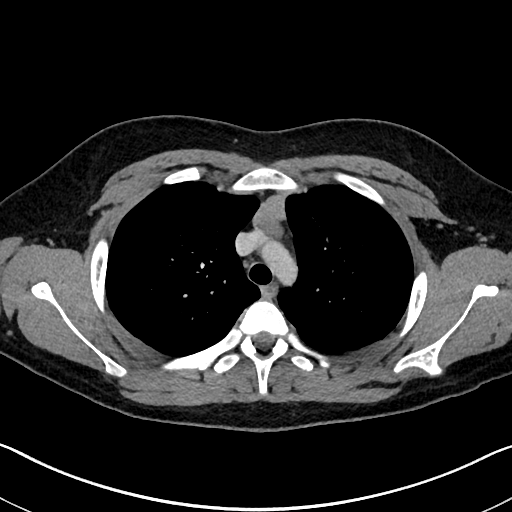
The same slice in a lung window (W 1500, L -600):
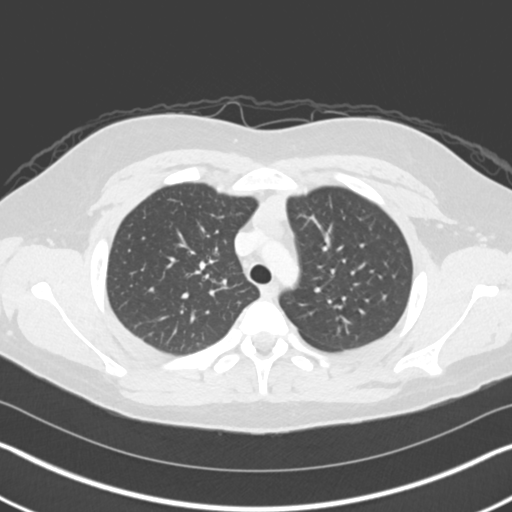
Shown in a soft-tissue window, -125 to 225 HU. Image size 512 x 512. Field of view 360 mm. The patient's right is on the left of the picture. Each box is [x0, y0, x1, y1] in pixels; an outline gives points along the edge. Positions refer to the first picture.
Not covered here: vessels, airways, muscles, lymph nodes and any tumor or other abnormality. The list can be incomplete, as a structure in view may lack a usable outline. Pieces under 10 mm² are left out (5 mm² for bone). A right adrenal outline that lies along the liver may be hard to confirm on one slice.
CT, axial slice, 13 y, male, contrast given.
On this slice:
Right lung: outline 183,182 204,182 218,192 256,199 257,208 235,235 233,246 245,277 257,287 259,296 241,311 218,341 186,355 173,355 149,345 120,322 108,301 106,272 112,242 124,217 159,188
Thymus: outline 275,194 281,195 284,199 283,205 285,211 285,219 281,222 281,225 283,227 283,235 279,239 265,235 261,229 257,228 252,223 252,219 260,205 268,197
Spinal canal: outline 261,331 265,331 271,334 273,337 273,344 269,349 260,350 254,346 254,338 256,334
Esophagus: outline 272,282 275,282 277,284 276,295 271,298 264,297 262,295 260,286 266,286
Left lung: outline 320,186 342,186 376,204 401,231 413,266 407,304 397,322 382,337 336,353 309,345 278,302 280,293 292,288 300,275 286,201 290,196 307,194 with a hole 326,234 330,239 330,245 324,251 322,248 326,244
Bones: outline 40,282 45,282 49,286 54,299 72,325 97,350 125,370 125,372 122,375 119,375 115,372 107,371 106,365 102,358 74,332 66,323 59,310 49,300 38,298 32,293 32,287; outline 101,241 104,242 107,246 107,259 103,284 102,310 98,306 94,298 90,278 92,256 94,250; outline 191,168 195,168 197,170 199,176 196,179 186,179 171,183 165,181 168,176; outline 258,302 268,302 277,309 287,327 285,333 273,334 266,330 261,330 249,334 242,331 237,342 217,355 204,369 197,367 166,367 177,359 201,352 217,344 232,330 240,331 240,325 246,312 252,305; outline 234,355 238,358 232,366 220,372 217,372 214,369 215,365 221,359 226,356; outline 261,168 268,168 271,170 275,170 277,172 282,172 292,180 295,184 295,187 286,189 274,187 265,187 257,189 234,188 234,185 245,175; outline 247,336 249,336 251,343 255,349 254,356 260,360 266,360 273,355 272,350 276,342 280,338 287,344 286,350 271,363 267,375 266,390 264,393 260,392 259,389 258,372 256,364 253,359 245,354 241,347 242,342; [289, 335, 307, 351]; [292, 356, 312, 370]; outline 339,175 355,178 366,184 379,195 382,202 379,202 348,186 338,178; outline 480,284 485,286 495,286 498,291 493,296 478,297 471,305 464,318 445,339 437,354 436,363 440,371 438,373 430,373 418,365 408,365 398,371 395,371 394,369 401,359 435,343 457,323 468,307 475,287; outline 421,273 424,273 426,276 425,299 422,308 411,327 405,333 401,334 406,324 412,287 414,281
Skin surface: outline 167,114 208,118 255,130 282,130 342,118 383,120 424,134 486,178 509,188 511,374 412,411 284,431 254,432 132,417 91,401 1,355 0,200 96,132 126,120